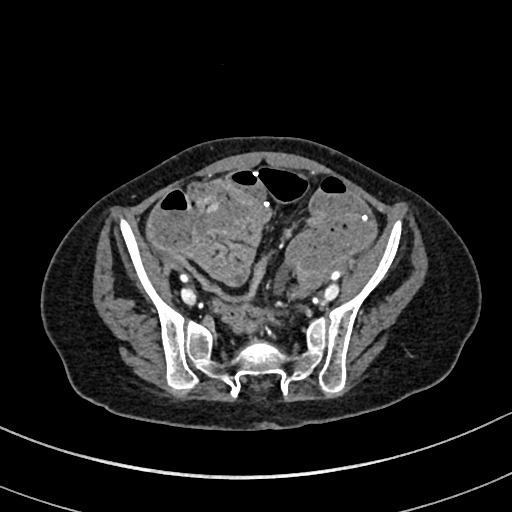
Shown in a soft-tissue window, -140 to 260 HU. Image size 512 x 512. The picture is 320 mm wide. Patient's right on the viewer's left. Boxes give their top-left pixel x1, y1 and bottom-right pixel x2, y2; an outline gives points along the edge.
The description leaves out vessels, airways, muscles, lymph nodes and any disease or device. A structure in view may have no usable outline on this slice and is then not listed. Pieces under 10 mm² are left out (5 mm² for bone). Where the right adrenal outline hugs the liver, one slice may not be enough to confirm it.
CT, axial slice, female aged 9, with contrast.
On this slice:
The large intestine is at outline [257, 166, 302, 174, 308, 179, 308, 189, 293, 203, 280, 203, 268, 195, 256, 208, 215, 233, 204, 233, 186, 250, 162, 251, 150, 241, 146, 234, 148, 217, 169, 191]; outline [175, 255, 185, 258, 206, 280, 235, 294, 244, 294, 249, 289, 253, 265, 264, 255, 268, 256, 265, 271, 259, 280, 254, 295, 246, 301, 228, 302, 230, 304, 241, 304, 241, 321, 244, 330, 242, 334, 236, 334, 209, 309, 208, 298, 214, 294, 204, 289, 192, 272, 173, 258]; outline [328, 175, 340, 178, 364, 200, 375, 219, 377, 234, 367, 249, 354, 254, 345, 268, 334, 271, 320, 288, 304, 298, 292, 299, 286, 249, 305, 230, 310, 199]. Small intestine: outline [261, 207, 271, 208, 272, 213, 263, 226, 248, 277, 241, 285, 227, 285, 214, 279, 200, 265, 184, 255, 185, 252, 193, 249, 203, 236, 218, 234]. The rectum is at outline [245, 303, 248, 303, 252, 306, 256, 305, 262, 308, 277, 317, 282, 324, 278, 326, 264, 322, 261, 324, 259, 329, 248, 333, 245, 329, 243, 321, 243, 307]. Bones: outline [123, 219, 132, 231, 144, 271, 155, 292, 184, 319, 182, 328, 185, 363, 198, 378, 188, 389, 178, 389, 168, 383, 159, 314, 137, 275, 120, 227, 120, 222]; outline [321, 318, 324, 320, 325, 332, 319, 361, 305, 377, 289, 381, 286, 394, 282, 391, 282, 377, 278, 373, 261, 371, 242, 374, 238, 378, 240, 387, 234, 397, 231, 394, 232, 389, 226, 382, 197, 367, 188, 353, 188, 324, 191, 321, 203, 326, 211, 334, 213, 341, 208, 359, 219, 368, 225, 369, 243, 350, 257, 343, 273, 347, 285, 359, 295, 358, 308, 351, 308, 328]; outline [397, 221, 400, 222, 401, 230, 393, 259, 383, 277, 360, 304, 352, 324, 345, 356, 345, 386, 338, 391, 326, 391, 320, 383, 320, 373, 328, 355, 329, 329, 332, 322, 329, 314, 358, 295, 371, 279, 383, 257, 392, 228]. The skin surface is at outline [238, 136, 287, 136, 328, 146, 411, 190, 452, 226, 477, 269, 481, 308, 477, 323, 455, 364, 440, 382, 389, 407, 357, 417, 291, 431, 248, 434, 189, 431, 130, 421, 93, 405, 77, 393, 46, 334, 40, 311, 44, 277, 60, 242, 92, 206, 126, 182, 191, 146].